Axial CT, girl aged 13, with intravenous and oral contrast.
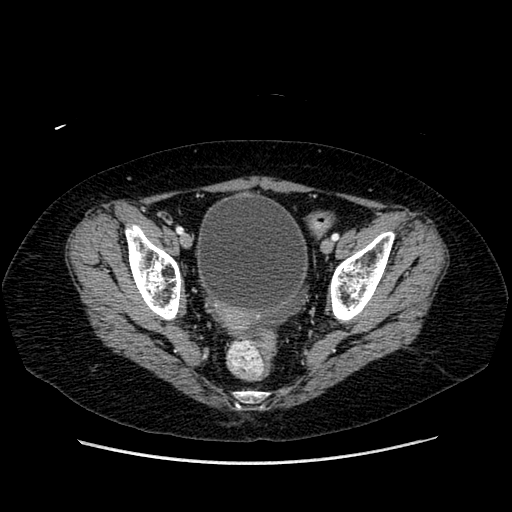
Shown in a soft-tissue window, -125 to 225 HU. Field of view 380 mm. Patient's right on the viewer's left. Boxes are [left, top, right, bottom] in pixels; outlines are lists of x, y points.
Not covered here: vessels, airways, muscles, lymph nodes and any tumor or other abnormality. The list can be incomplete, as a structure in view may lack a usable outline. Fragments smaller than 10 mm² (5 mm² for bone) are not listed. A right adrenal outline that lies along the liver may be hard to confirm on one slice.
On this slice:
Urinary bladder at outline 242,194 263,196 283,207 297,224 305,243 306,268 299,285 289,298 272,307 253,308 221,301 201,282 198,240 202,223 216,204. Rectum: [227, 330, 278, 381]. Large intestine: [305, 208, 334, 237]. The bones are at outline 135,225 152,244 170,256 178,267 180,295 177,311 172,318 167,319 151,309 136,285 130,266 126,236 126,230 131,230; [233, 392, 268, 404]; [236, 404, 239, 407]; outline 386,232 391,232 393,239 385,267 371,297 354,316 346,320 338,318 334,314 331,301 331,281 334,272 342,262 363,249 380,234. Skin surface: outline 217,140 288,140 342,148 402,170 447,199 479,232 507,287 503,318 485,365 456,385 367,425 297,441 251,443 196,441 133,429 88,411 35,376 20,354 1,292 2,278 34,223 55,200 94,174 162,150.